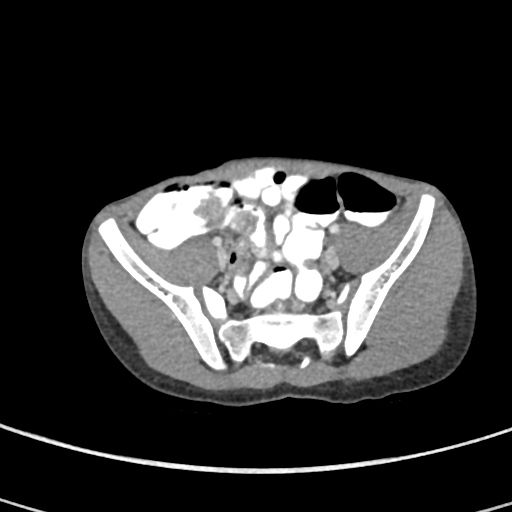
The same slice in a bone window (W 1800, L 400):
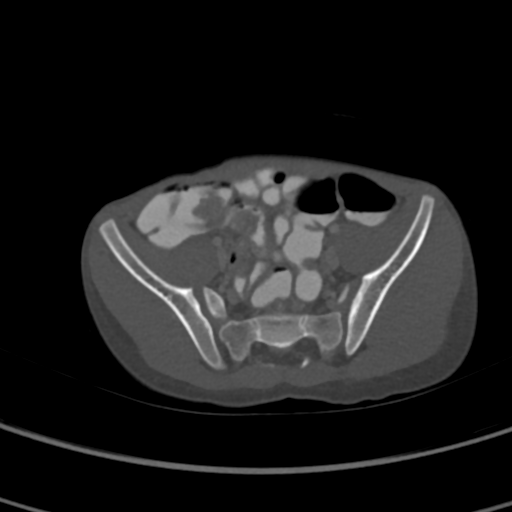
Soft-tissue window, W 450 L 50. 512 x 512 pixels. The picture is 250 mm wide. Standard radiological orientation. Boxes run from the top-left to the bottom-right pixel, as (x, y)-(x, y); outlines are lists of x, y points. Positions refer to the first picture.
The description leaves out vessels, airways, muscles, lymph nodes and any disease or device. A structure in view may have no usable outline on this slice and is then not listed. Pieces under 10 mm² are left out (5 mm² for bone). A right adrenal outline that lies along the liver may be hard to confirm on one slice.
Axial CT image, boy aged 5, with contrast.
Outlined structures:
| Label | Position |
|---|---|
| Small intestine | outline (268, 166) (308, 177) (291, 198) (293, 211) (288, 218) (289, 230) (280, 245) (269, 252) (266, 270) (244, 301) (232, 287) (223, 235) (208, 217) (197, 214) (196, 209) (222, 178) (239, 179) |
| Large intestine | outline (206, 179) (217, 179) (217, 182) (194, 212) (197, 216) (207, 218) (213, 224) (212, 231) (192, 235) (177, 247) (166, 250) (152, 244) (137, 228) (135, 219) (138, 213) (159, 189) (172, 182); outline (343, 171) (358, 171) (369, 176) (396, 194) (400, 205) (375, 227) (352, 222) (343, 216) (328, 225) (318, 259) (323, 284) (315, 300) (306, 302) (292, 296) (254, 309) (249, 302) (250, 293) (268, 269) (271, 253) (282, 245) (292, 228) (290, 217) (295, 210) (292, 200) (297, 191) (311, 178) |
| Skeleton | outline (110, 218) (114, 220) (128, 245) (151, 270) (171, 284) (190, 286) (193, 289) (202, 313) (212, 327) (223, 368) (214, 368) (203, 359) (171, 309) (118, 261) (98, 229); (202, 286)-(226, 319); outline (335, 311) (341, 314) (343, 332) (338, 344) (327, 352) (321, 351) (314, 337) (302, 337) (287, 348) (276, 348) (263, 342) (253, 341) (249, 345) (248, 353) (238, 361) (232, 357) (230, 350) (219, 336) (221, 326) (229, 320) (241, 322) (255, 316) (278, 312) (323, 316); (301, 358)-(308, 367); (337, 285)-(349, 303); outline (424, 194) (434, 199) (424, 240) (413, 259) (390, 286) (365, 337) (356, 350) (348, 355) (344, 345) (347, 316) (351, 301) (361, 283) (361, 277) (381, 265) (393, 253) (411, 225) |
| Outer skin contour | outline (244, 156) (315, 158) (379, 174) (413, 178) (435, 187) (451, 203) (471, 251) (477, 311) (469, 348) (450, 374) (420, 389) (357, 403) (284, 398) (247, 407) (224, 407) (155, 391) (120, 363) (98, 330) (84, 291) (82, 246) (88, 227) (105, 206) (129, 194) (169, 178) |